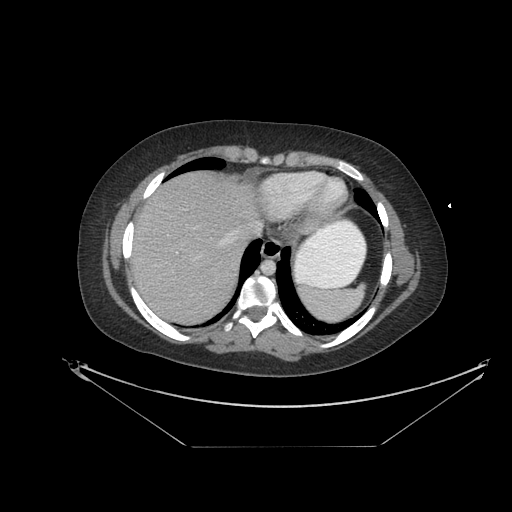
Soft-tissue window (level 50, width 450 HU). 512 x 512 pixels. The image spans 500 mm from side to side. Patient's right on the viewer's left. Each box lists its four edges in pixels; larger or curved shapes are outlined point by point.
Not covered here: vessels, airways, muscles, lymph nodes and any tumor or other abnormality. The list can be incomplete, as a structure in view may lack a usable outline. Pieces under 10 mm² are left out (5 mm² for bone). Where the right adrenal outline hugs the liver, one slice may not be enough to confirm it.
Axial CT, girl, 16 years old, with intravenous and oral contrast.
Structures:
Spinal canal at left=249, top=306, right=265, bottom=319. The right lung is at outline (199, 158) (219, 158) (224, 162) (224, 165) (222, 167) (212, 169) (191, 169) (189, 171) (184, 171) (180, 173) (177, 171) (181, 166) (193, 160) (197, 160); left=240, top=240, right=261, bottom=281; 9.7 cm². Left lung: outline (284, 248) (288, 248) (289, 250) (289, 275) (299, 302) (305, 311) (314, 320) (324, 325) (322, 329) (319, 329) (316, 332) (312, 332) (311, 329) (307, 330) (302, 328) (301, 326) (305, 323) (304, 321) (296, 324) (290, 318) (282, 305) (278, 292) (276, 270) (277, 264) (282, 259) (281, 252); outline (357, 188) (364, 190) (371, 199) (376, 211) (374, 215) (363, 207) (354, 198) (354, 191); 16.0 cm². Heart at outline (298, 171) (318, 171) (340, 177) (347, 188) (346, 200) (332, 212) (319, 217) (304, 214) (277, 221) (270, 220) (265, 216) (260, 204) (260, 184) (274, 173); 34.8 cm². The esophagus is at left=260, top=238, right=281, bottom=259; 3.5 cm². The liver is at outline (202, 170) (216, 171) (243, 183) (259, 205) (264, 229) (259, 238) (252, 239) (244, 247) (235, 287) (225, 305) (201, 322) (180, 325) (156, 314) (140, 294) (132, 272) (132, 244) (138, 219) (153, 192) (182, 174); 143.6 cm². Spleen at left=297, top=283, right=365, bottom=322; 17.0 cm². The stomach is at outline (341, 218) (349, 218) (357, 226) (366, 243) (365, 257) (355, 278) (349, 284) (339, 288) (296, 283) (293, 271) (294, 259) (300, 245) (321, 227); 37.4 cm². Bones at left=122, top=223, right=134, bottom=257; outline (132, 289) (134, 289) (137, 292) (142, 301) (161, 320) (170, 325) (178, 333) (188, 338) (186, 340) (174, 339) (156, 329) (142, 315) (138, 309) (132, 295); outline (161, 173) (163, 173) (163, 176) (159, 185) (147, 197) (144, 197) (143, 194) (149, 183) (157, 175); left=226, top=324, right=231, bottom=330; left=234, top=310, right=239, bottom=317; outline (249, 278) (252, 278) (254, 280) (254, 283) (251, 287) (255, 297) (261, 302) (261, 305) (254, 304) (242, 309) (238, 304) (238, 300) (243, 286); outline (260, 276) (263, 276) (271, 281) (275, 290) (275, 294) (271, 302) (273, 304) (277, 303) (279, 305) (288, 319) (299, 330) (301, 333) (300, 335) (296, 335) (290, 332) (282, 324) (278, 316) (273, 311) (271, 314) (276, 318) (275, 322) (261, 330) (255, 337) (252, 335) (250, 330) (239, 321) (241, 318) (245, 317) (254, 323) (259, 322) (268, 311) (269, 307) (266, 304) (268, 298) (263, 286) (258, 282) (257, 279); left=262, top=159, right=265, bottom=162; outline (371, 308) (374, 309) (371, 317) (352, 336) (335, 345) (327, 347) (322, 346) (335, 340) (345, 329) (356, 322); outline (340, 162) (347, 164) (355, 169) (361, 175) (362, 178) (357, 179) (340, 169) (338, 167); outline (379, 203) (384, 207) (388, 217) (388, 224) (386, 226) (382, 223) (378, 213) (377, 205); left=380, top=254, right=392, bottom=284. The skin surface is at outline (206, 120) (315, 124) (363, 136) (392, 152) (425, 195) (443, 236) (447, 280) (436, 309) (394, 343) (362, 361) (341, 369) (298, 377) (255, 377) (193, 367) (137, 351) (104, 334) (89, 317) (78, 282) (78, 232) (86, 203) (103, 174) (134, 145) (166, 128).